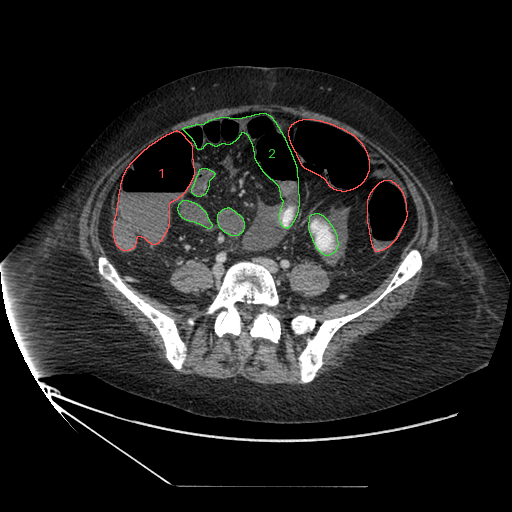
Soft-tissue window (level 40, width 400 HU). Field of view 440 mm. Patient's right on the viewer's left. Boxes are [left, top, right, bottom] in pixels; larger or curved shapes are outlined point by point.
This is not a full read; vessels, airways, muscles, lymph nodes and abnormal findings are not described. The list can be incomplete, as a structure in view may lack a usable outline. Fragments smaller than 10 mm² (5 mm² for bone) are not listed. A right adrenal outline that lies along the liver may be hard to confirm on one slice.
Axial CT, 16 y, boy, with intravenous and oral contrast.
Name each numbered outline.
1: large intestine
2: small intestine
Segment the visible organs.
Small intestine: outline 182,200 188,200 199,205 206,212 212,226 210,228 207,228 198,223 182,218 177,210 178,204; outline 259,113 270,115 276,122 297,167 299,206 294,221 287,228 279,221 283,201 279,188 256,162 252,144 245,133 242,132 230,144 214,146 207,143 203,148 197,149 182,129 203,124 214,118 241,118; outline 201,168 207,168 213,171 215,174 209,181 209,186 206,193 201,196 196,196 191,192 191,188 198,171; outline 227,207 234,210 243,218 244,228 243,231 238,235 230,235 224,232 218,225 217,214 222,209; outline 314,213 319,213 323,215 332,225 337,235 337,248 333,253 329,255 324,255 316,248 310,235 308,229 309,216; 53.1 cm²
Large intestine: outline 176,130 192,145 193,178 185,192 169,204 169,224 162,239 151,244 138,236 133,248 122,250 113,237 122,176 144,149; outline 302,119 333,124 351,133 362,143 368,155 369,171 360,185 346,191 333,189 322,177 301,165 290,143 288,130 291,124; outline 383,180 391,180 401,189 405,197 407,216 397,238 388,247 375,251 371,244 367,223 367,199 372,189; 92.9 cm²
Bones: outline 101,257 106,259 128,289 140,299 173,320 177,333 185,347 184,360 179,369 177,369 167,358 164,341 155,324 108,279 102,276 99,271 99,259; outline 254,259 261,260 263,266 269,271 275,285 278,301 275,305 253,302 247,305 243,301 236,301 233,305 238,312 240,332 237,335 226,332 219,336 214,329 215,321 221,312 226,312 228,309 221,306 208,313 209,308 216,298 228,270 236,264 241,262 250,263; outline 261,314 271,314 279,321 280,336 276,343 267,338 251,336 250,330 253,327 254,321; outline 299,315 314,318 315,323 313,328 310,330 308,329 303,333 296,333 292,327 292,321; outline 413,250 417,251 420,255 420,268 411,277 388,292 363,313 340,326 329,340 322,354 322,363 315,372 315,375 311,380 303,382 301,380 301,362 299,357 306,348 308,340 314,338 325,320 340,318 359,311 377,299 387,288 406,256
Skin surface: outline 225,66 288,66 344,78 384,100 426,140 510,282 499,333 489,359 481,369 403,405 362,417 315,425 269,425 198,417 129,395 88,375 59,375 47,380 38,380 33,375 16,342 1,298 1,258 35,224 84,153 119,114 164,84 195,72